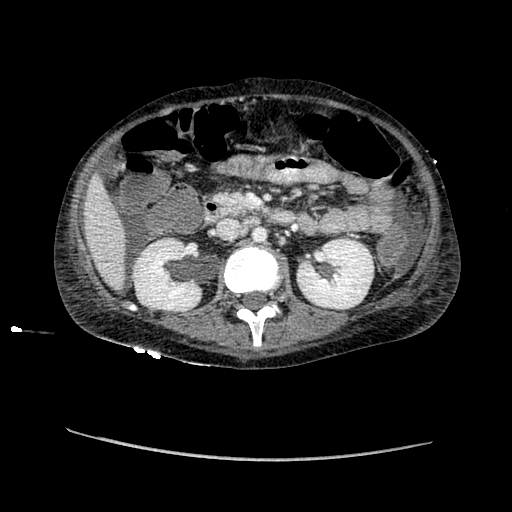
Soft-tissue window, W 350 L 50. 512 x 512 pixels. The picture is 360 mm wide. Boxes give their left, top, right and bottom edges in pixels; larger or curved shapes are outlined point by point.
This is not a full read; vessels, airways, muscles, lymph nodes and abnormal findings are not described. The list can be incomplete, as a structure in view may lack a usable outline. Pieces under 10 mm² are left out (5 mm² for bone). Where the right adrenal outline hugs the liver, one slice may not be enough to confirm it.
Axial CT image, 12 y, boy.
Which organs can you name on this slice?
Liver, large intestine, right kidney, duodenum, pancreas, small intestine, spinal canal and left kidney.
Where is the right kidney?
Outline (163, 237) (178, 238) (184, 244) (192, 242) (198, 247) (198, 257) (188, 256) (166, 263) (173, 278) (193, 280) (201, 287) (203, 291) (201, 300) (191, 309) (179, 312) (150, 309) (143, 306) (136, 296) (133, 282) (136, 259) (149, 243).
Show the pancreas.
At left=213, top=192, right=255, bottom=216.
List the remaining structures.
- Liver: outline (94, 171) (99, 172) (103, 186) (117, 210) (125, 230) (125, 287) (121, 292) (113, 290) (103, 279) (90, 253) (84, 231) (84, 197) (88, 181)
- Large intestine: outline (211, 102) (233, 103) (241, 110) (241, 124) (229, 138) (227, 156) (208, 162) (194, 151) (171, 166) (171, 181) (184, 182) (195, 191) (203, 224) (193, 233) (168, 232) (149, 237) (141, 215) (124, 215) (118, 208) (117, 195) (125, 166) (117, 139) (133, 126) (165, 116) (175, 109); outline (339, 109) (372, 121) (412, 164) (411, 175) (404, 187) (407, 249) (392, 267) (382, 265) (376, 255) (378, 240) (394, 220) (394, 194) (390, 182) (386, 178) (368, 178) (343, 167) (322, 149) (318, 140) (306, 138) (299, 129) (298, 121) (304, 114) (313, 112) (330, 116)
- Duodenum: left=203, top=199, right=219, bottom=225; left=260, top=206, right=294, bottom=226
- Small intestine: outline (270, 153) (315, 158) (367, 180) (385, 180) (393, 193) (391, 224) (381, 233) (343, 232) (308, 236) (298, 225) (300, 215) (308, 214) (319, 220) (330, 209) (346, 210) (362, 202) (362, 198) (348, 193) (339, 181) (279, 185) (218, 174) (213, 169) (214, 164) (234, 155)
- Spinal canal: left=244, top=291, right=265, bottom=308
- Left kidney: outline (335, 239) (352, 239) (362, 243) (370, 252) (374, 263) (373, 279) (365, 297) (358, 305) (347, 309) (329, 309) (314, 305) (301, 292) (296, 280) (298, 265) (303, 260) (311, 262) (324, 278) (332, 276) (335, 271) (334, 264) (317, 261) (313, 253) (324, 243)
- Skeleton: left=224, top=247, right=277, bottom=292; outline (265, 306) (275, 306) (277, 309) (272, 316) (267, 317) (264, 320) (260, 345) (255, 346) (252, 331) (249, 324) (244, 319) (238, 317) (237, 312) (243, 308) (249, 310) (256, 316) (258, 312)
- Outer skin contour: outline (254, 77) (299, 78) (335, 86) (388, 113) (428, 152) (445, 188) (460, 260) (455, 293) (432, 325) (404, 339) (309, 363) (272, 369) (235, 369) (196, 365) (143, 353) (92, 335) (70, 316) (56, 284) (54, 237) (68, 181) (85, 152) (108, 129) (159, 97) (185, 88) (218, 86)